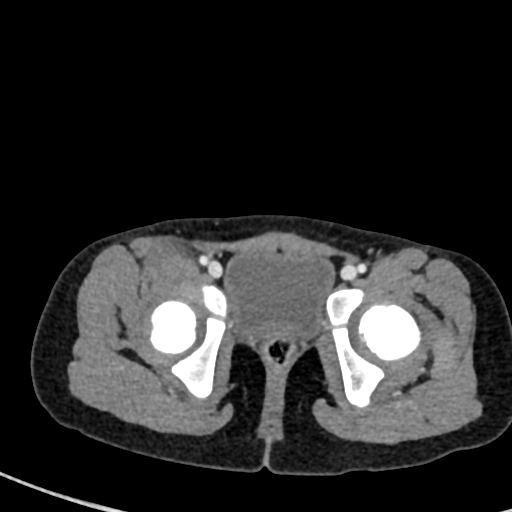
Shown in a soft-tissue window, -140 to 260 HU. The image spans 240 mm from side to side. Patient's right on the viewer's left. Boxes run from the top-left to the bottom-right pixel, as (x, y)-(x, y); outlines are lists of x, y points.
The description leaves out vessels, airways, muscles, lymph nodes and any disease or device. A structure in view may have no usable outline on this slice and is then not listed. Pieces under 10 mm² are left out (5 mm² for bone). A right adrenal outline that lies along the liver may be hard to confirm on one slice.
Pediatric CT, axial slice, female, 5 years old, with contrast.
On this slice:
The urinary bladder is at outline (245, 252) (319, 256) (331, 261) (334, 281) (321, 307) (321, 327) (315, 336) (304, 337) (285, 322) (252, 332) (243, 332) (236, 326) (224, 277) (229, 259). Rectum: (263, 336)-(296, 368). Right femoral head: (149, 300)-(195, 352). Left femoral head: outline (376, 305) (397, 305) (407, 311) (412, 317) (417, 325) (420, 339) (418, 345) (409, 354) (398, 359) (382, 359) (364, 344) (358, 331) (360, 319) (365, 311). Other bones: outline (208, 318) (221, 320) (225, 327) (215, 357) (211, 391) (205, 397) (198, 397) (172, 372) (172, 367) (191, 355) (204, 342); (202, 286)-(226, 316); outline (343, 289) (358, 289) (363, 295) (362, 300) (351, 312) (347, 321) (337, 327) (344, 327) (347, 330) (349, 344) (360, 357) (383, 372) (382, 378) (369, 396) (368, 403) (361, 407) (351, 403) (345, 394) (332, 332) (337, 327) (331, 322) (327, 310) (329, 296). The skin surface is at outline (252, 214) (298, 215) (338, 222) (452, 250) (476, 262) (510, 305) (510, 430) (480, 447) (415, 467) (301, 479) (265, 473) (217, 473) (160, 463) (110, 449) (57, 423) (36, 395) (30, 358) (42, 310) (69, 261) (93, 242) (139, 226) (179, 218).